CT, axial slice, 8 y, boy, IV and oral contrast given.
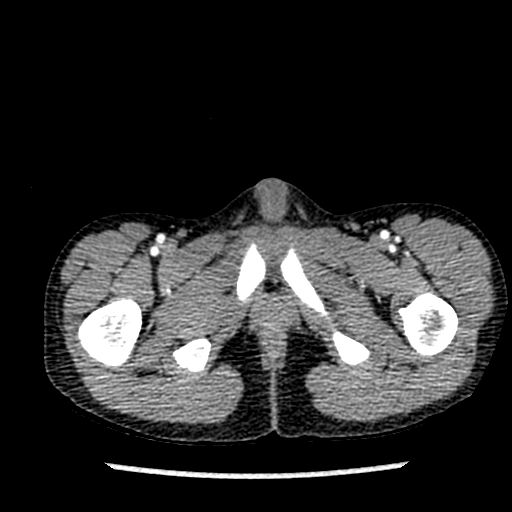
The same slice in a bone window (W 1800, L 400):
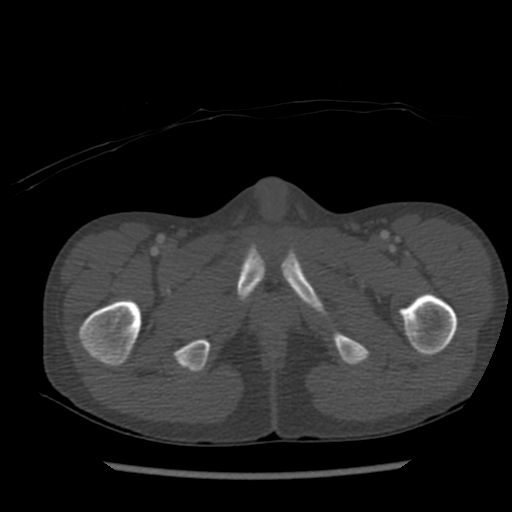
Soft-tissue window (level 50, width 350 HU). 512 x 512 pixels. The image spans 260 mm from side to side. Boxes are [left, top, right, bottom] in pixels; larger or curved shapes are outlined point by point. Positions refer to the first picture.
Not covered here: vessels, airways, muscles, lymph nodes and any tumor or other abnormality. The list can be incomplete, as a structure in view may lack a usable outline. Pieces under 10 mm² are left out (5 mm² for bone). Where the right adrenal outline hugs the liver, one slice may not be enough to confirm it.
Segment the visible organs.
Rectum: [259, 304, 286, 332]. Right proximal femur at outline 124,300 137,305 141,315 141,325 127,360 120,365 109,365 88,352 80,339 79,329 92,312. The left proximal femur is at outline 423,293 431,294 446,302 458,318 457,330 449,344 442,350 429,354 420,351 413,345 402,316 403,307. Other bones: [173, 338, 210, 371]; outline 253,244 263,260 265,271 263,278 253,290 246,296 245,299 241,299 237,292 237,281 240,275 241,266 244,259; outline 290,250 292,250 295,254 303,274 314,289 316,295 321,302 322,310 318,310 303,301 284,278 281,264; [333, 333, 369, 364]. Skin surface: outline 271,178 295,186 335,212 401,202 433,203 460,212 483,232 500,262 509,298 489,359 470,393 447,411 389,435 338,441 265,437 238,445 156,441 96,417 63,396 50,381 44,364 43,309 50,271 67,241 88,223 113,214 147,212 203,216 219,209 250,186.